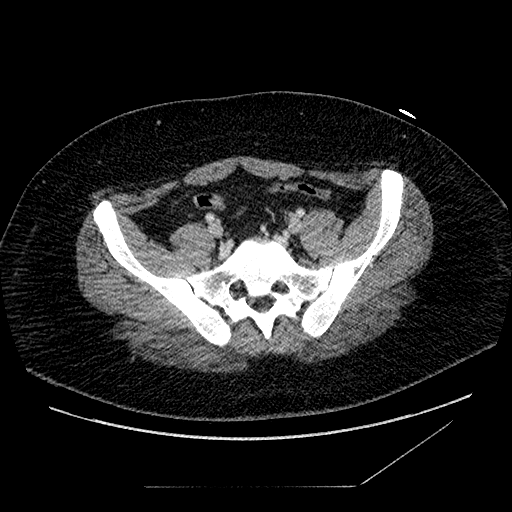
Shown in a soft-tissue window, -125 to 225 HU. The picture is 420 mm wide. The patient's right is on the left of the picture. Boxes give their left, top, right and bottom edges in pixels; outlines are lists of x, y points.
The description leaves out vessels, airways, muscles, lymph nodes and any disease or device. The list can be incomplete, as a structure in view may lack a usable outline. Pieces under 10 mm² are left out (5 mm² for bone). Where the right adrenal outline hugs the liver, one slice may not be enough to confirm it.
Pediatric CT, axial slice, 16-year-old male, with intravenous and oral contrast.
Anatomy:
- Large intestine: left=193, top=192, right=225, bottom=210; outline (292, 179) (308, 182) (325, 190) (329, 190) (330, 195) (327, 199) (323, 199) (307, 194) (277, 193) (272, 191) (271, 184) (273, 182); about 8.5 cm² on this slice
- Skeleton: outline (386, 170) (396, 172) (402, 180) (395, 229) (372, 256) (328, 327) (319, 335) (310, 334) (302, 325) (311, 304) (308, 299) (300, 304) (294, 315) (278, 314) (267, 337) (251, 316) (233, 320) (220, 305) (213, 304) (211, 307) (228, 326) (230, 336) (222, 344) (211, 342) (175, 305) (112, 255) (94, 219) (98, 205) (108, 202) (128, 249) (145, 269) (162, 278) (185, 279) (212, 271) (249, 240) (258, 244) (277, 242) (299, 266) (319, 270) (354, 260) (371, 245) (380, 226) (382, 174) with a hole (239, 279) (251, 295) (270, 293) (276, 299) (268, 311) (257, 312) (243, 298) (235, 300) (232, 297) (229, 287) with a hole (276, 281) (284, 283) (288, 291) (284, 294) (273, 292) (271, 286)
- Outer skin contour: outline (276, 90) (346, 98) (403, 118) (446, 144) (497, 193) (509, 215) (511, 272) (509, 295) (494, 343) (476, 357) (386, 399) (328, 415) (255, 423) (189, 423) (138, 415) (86, 399) (32, 374) (12, 332) (2, 295) (0, 272) (1, 233) (32, 177) (72, 140) (125, 112) (177, 100)